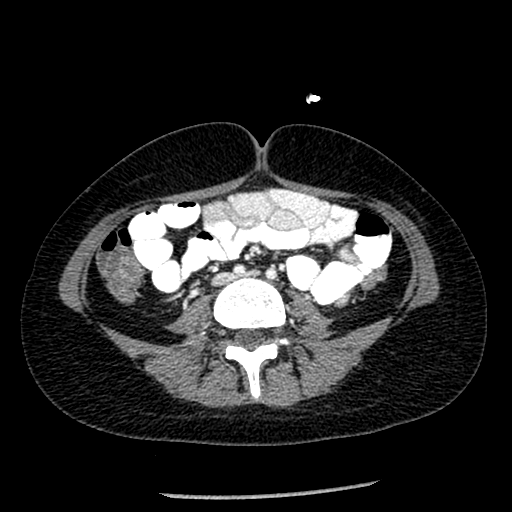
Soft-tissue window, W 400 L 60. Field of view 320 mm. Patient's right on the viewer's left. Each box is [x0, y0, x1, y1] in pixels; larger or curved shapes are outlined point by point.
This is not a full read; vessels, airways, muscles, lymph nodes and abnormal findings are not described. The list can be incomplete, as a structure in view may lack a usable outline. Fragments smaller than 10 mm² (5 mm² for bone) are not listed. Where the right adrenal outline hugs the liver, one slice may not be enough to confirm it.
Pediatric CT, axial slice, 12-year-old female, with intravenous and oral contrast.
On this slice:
Large intestine: outline 120,226 124,226 127,229 132,241 133,253 144,269 141,283 136,291 136,298 129,304 120,302 110,293 96,266 96,255 101,240 109,231; outline 383,264 387,264 388,266 387,278 385,280 379,281 369,291 362,290 360,286 361,282 371,272; about 11.8 cm² on this slice
Small intestine: outline 266,186 301,192 379,215 392,230 387,258 366,274 354,292 337,306 323,305 309,293 294,287 287,278 285,260 293,254 304,254 324,266 337,258 343,241 331,248 313,245 290,250 272,250 250,242 238,258 209,262 174,291 156,288 151,279 152,273 136,256 127,226 135,215 155,211 163,204 187,200 202,203 229,192; about 73.2 cm² on this slice
Skeleton: outline 236,280 260,280 272,286 281,297 285,321 279,326 251,328 231,328 220,323 214,317 216,299 226,286; outline 271,343 274,343 276,345 277,354 274,358 267,358 260,364 258,373 260,391 259,395 256,398 252,395 250,391 250,385 246,370 235,359 228,359 225,356 225,349 229,345 233,345 242,347 250,352 261,345 267,345
Outer skin contour: outline 208,122 236,124 260,139 292,124 312,124 337,130 384,154 443,207 460,229 477,262 487,303 487,332 480,363 467,385 450,403 427,417 369,435 290,446 238,447 119,437 72,419 48,400 30,373 20,336 22,297 44,238 80,194 128,154 164,134